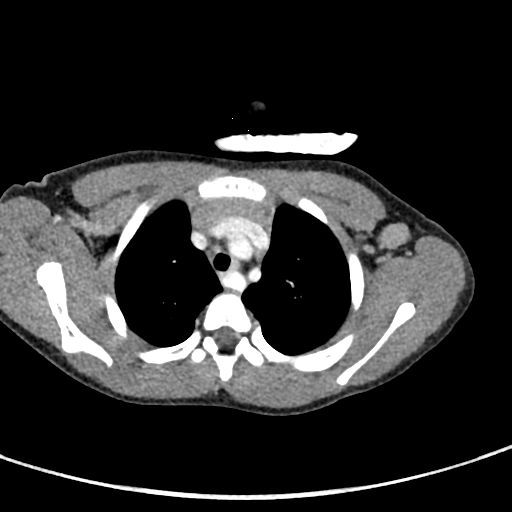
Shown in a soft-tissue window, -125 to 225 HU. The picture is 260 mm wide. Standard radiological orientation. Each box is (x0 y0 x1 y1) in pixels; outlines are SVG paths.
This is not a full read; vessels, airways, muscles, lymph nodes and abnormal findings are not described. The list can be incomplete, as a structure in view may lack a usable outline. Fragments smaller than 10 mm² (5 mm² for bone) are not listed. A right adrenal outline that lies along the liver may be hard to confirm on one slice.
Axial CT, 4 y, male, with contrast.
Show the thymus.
Outline M223 198L243 199L267 205L271 210L270 231L267 232L261 225L240 214L227 215L206 228L200 229L195 227L192 222L193 210L201 204Z.
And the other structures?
- Right lung: outline M173 202L185 207L189 242L205 257L220 289L196 313L191 332L182 341L158 345L128 323L116 293V273L124 251L138 231L159 210Z
- Spinal canal: (214 327 238 349)
- Esophagus: (221 270 245 290)
- Left lung: outline M283 206L309 215L329 231L343 255L349 277V303L340 323L320 343L298 353H285L269 343L262 332L260 320L250 308V288L262 279V265L272 243L274 219Z with a hole M286 277L300 286L291 289L283 280Z
- Bones: outline M47 262H56L61 267L69 318L86 337L104 350L112 361L110 365L88 352L82 350L68 352L62 347L60 327L49 306L46 293L38 283L36 276L37 270Z; outline M107 297L111 298L114 301L121 312L125 323V336L120 335L110 321L106 305Z; outline M143 204H145L148 207L147 211L132 236L119 254L114 258L124 228L137 209Z; outline M196 332L199 334V339L194 349H200L205 354L203 358L198 362L192 359L191 351L184 357L162 363L147 362L140 356V354L152 350L176 346L184 342Z; (199 176 265 200); outline M258 327L263 339L273 349L291 359L324 350L349 335L352 339L347 349L335 362L324 369L314 371L300 370L288 360H269L263 353L261 354L263 359L261 364L254 365L241 353L232 365L231 375L226 380H223L220 377L216 361L203 346L204 339L210 337L213 340L217 347L215 352L219 356H234L236 354V346L243 337L258 351L259 349L252 341V334Z; (204 294 250 331); (299 198 326 221); outline M406 302L411 303L414 307L415 311L412 316L400 324L387 337L377 350L349 377L344 384L338 383L337 379L339 376L348 368L361 360L376 345L390 326L398 308L403 303Z; (349 255 363 308)
- Skin surface: outline M130 150L191 152L222 163L329 159L357 167L435 221L459 243L473 273L469 305L434 348L395 378L301 414L273 416L213 406L144 405L100 393L67 375L1 325L0 195L2 190L57 170Z